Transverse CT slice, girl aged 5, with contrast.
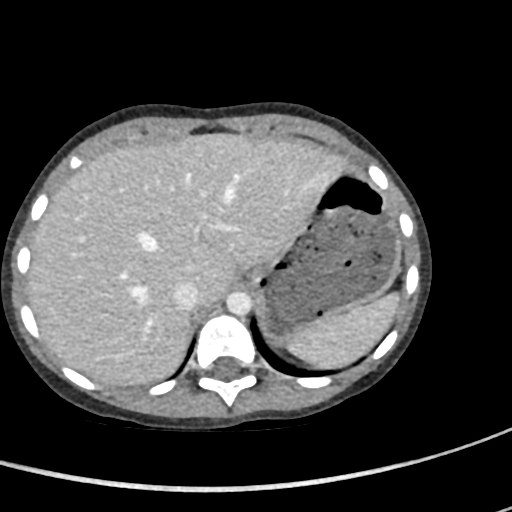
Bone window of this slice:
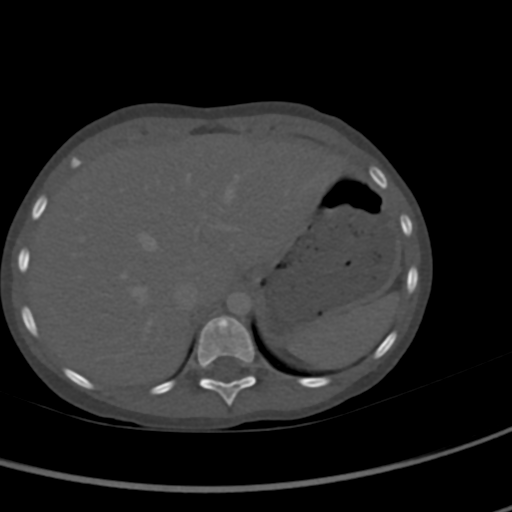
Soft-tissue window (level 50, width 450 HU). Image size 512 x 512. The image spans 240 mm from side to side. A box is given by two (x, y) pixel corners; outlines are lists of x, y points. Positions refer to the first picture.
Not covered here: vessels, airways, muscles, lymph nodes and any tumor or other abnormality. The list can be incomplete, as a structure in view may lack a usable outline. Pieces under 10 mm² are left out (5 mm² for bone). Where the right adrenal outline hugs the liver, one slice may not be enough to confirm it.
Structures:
- Vertebral canal: outline (222, 359) (230, 359) (235, 363) (239, 370) (239, 373) (235, 378) (225, 381) (214, 375) (214, 366) (219, 360)
- Left lung: outline (254, 329) (256, 330) (259, 338) (265, 347) (275, 357) (290, 368) (293, 368) (301, 373) (293, 374) (277, 369) (262, 354) (258, 348) (255, 340)
- Liver: outline (201, 136) (238, 136) (306, 146) (335, 156) (345, 166) (323, 189) (311, 216) (298, 234) (276, 255) (244, 269) (220, 300) (210, 305) (201, 304) (198, 284) (192, 279) (182, 279) (174, 285) (171, 302) (187, 314) (191, 327) (185, 353) (169, 375) (156, 381) (133, 384) (107, 383) (89, 377) (48, 348) (30, 303) (27, 277) (38, 227) (61, 190) (102, 154) (119, 148) (160, 146)
- Spleen: outline (394, 291) (398, 293) (399, 298) (391, 326) (368, 352) (355, 361) (338, 368) (319, 368) (298, 358) (286, 347) (300, 332) (347, 314)
- Stomach: outline (348, 169) (359, 172) (378, 189) (389, 205) (399, 239) (399, 263) (395, 277) (379, 296) (299, 330) (284, 346) (276, 345) (264, 334) (260, 324) (252, 272) (282, 254) (297, 239) (314, 215) (324, 191)
- Bone: (17, 247)-(30, 272); (21, 306)-(38, 337); (31, 195)-(47, 220); (63, 367)-(94, 389); (70, 157)-(81, 168); (150, 380)-(175, 394); outline (222, 315) (235, 318) (246, 329) (253, 346) (253, 359) (250, 363) (243, 364) (240, 359) (232, 355) (219, 355) (207, 367) (203, 368) (199, 364) (196, 351) (200, 333) (208, 321); outline (248, 375) (252, 375) (255, 378) (255, 383) (249, 387) (241, 389) (236, 394) (230, 405) (218, 392) (206, 389) (199, 384) (199, 381) (204, 377) (228, 383); (297, 377)-(330, 388); (369, 166)-(387, 189); (373, 331)-(396, 358); (399, 214)-(412, 236); (406, 266)-(418, 293)
- Body surface (skin): outline (256, 102) (299, 104) (342, 121) (381, 153) (408, 188) (419, 208) (429, 240) (431, 281) (423, 314) (406, 349) (389, 371) (368, 388) (327, 409) (296, 419) (247, 423) (217, 431) (167, 431) (96, 415) (67, 401) (33, 369) (1, 316) (1, 244) (34, 181) (72, 136) (123, 108) (142, 104) (218, 107)